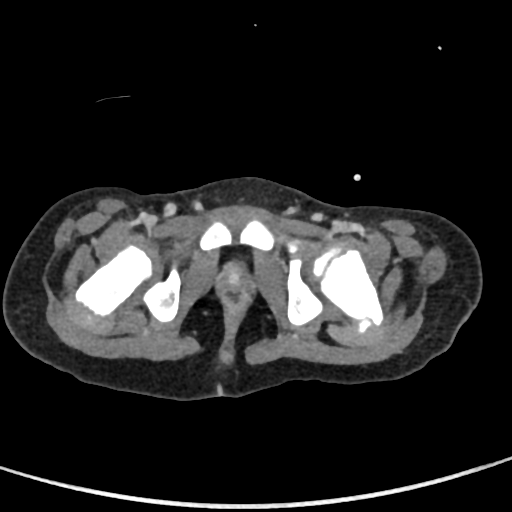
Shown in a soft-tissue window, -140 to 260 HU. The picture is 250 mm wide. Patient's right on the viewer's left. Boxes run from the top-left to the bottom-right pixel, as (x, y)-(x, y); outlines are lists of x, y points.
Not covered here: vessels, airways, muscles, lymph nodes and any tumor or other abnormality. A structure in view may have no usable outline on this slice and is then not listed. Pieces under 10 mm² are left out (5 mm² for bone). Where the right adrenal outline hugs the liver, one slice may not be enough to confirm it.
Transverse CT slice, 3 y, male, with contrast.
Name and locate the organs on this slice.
The rectum is at (221, 288)-(247, 313). Prostate: (220, 260)-(249, 285). Right proximal femur at outline (129, 246) (138, 247) (149, 258) (151, 269) (146, 278) (106, 315) (99, 315) (83, 307) (76, 298) (79, 287) (114, 256). Left proximal femur at outline (333, 246) (356, 249) (359, 252) (377, 292) (383, 312) (383, 320) (379, 325) (375, 325) (366, 317) (350, 317) (322, 292) (319, 279) (314, 272) (314, 260). The other bones are at (144, 271)-(179, 321); (200, 223)-(231, 249); (240, 221)-(273, 249); (288, 260)-(321, 325); (358, 318)-(371, 331). Skin surface: outline (239, 176) (278, 182) (325, 202) (346, 207) (411, 208) (446, 218) (465, 232) (479, 255) (483, 283) (473, 312) (442, 353) (420, 369) (397, 379) (371, 383) (299, 380) (237, 397) (218, 396) (191, 401) (129, 393) (77, 379) (31, 355) (1, 323) (1, 282) (28, 233) (59, 200) (100, 186) (140, 193) (163, 193).